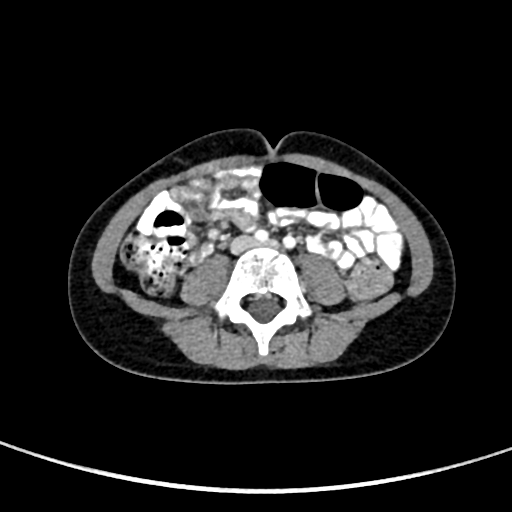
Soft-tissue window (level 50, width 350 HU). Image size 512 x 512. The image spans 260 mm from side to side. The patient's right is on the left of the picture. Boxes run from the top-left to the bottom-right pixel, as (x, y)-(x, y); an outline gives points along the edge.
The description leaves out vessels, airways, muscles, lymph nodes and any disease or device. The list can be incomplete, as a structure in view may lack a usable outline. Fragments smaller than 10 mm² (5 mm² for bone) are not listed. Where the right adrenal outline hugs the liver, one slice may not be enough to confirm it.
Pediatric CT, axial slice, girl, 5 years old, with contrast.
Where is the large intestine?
Outline (166, 209) (178, 210) (183, 214) (184, 231) (190, 250) (184, 271) (176, 277) (173, 292) (168, 297) (159, 298) (147, 294) (141, 288) (137, 274) (124, 266) (119, 252) (122, 242) (131, 231) (138, 230) (149, 236) (153, 231) (155, 218); outline (271, 160) (296, 162) (325, 172) (349, 176) (362, 186) (363, 200) (356, 208) (344, 212) (333, 212) (320, 207) (288, 209) (272, 206) (263, 199) (257, 188) (260, 169) (264, 163); (345, 256)-(394, 301).
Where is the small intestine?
Outline (250, 165) (258, 166) (255, 179) (259, 197) (256, 228) (251, 232) (243, 232) (230, 221) (219, 218) (210, 222) (196, 221) (193, 230) (199, 243) (206, 238) (210, 229) (219, 228) (221, 231) (213, 243) (213, 251) (198, 264) (188, 263) (192, 244) (187, 234) (186, 216) (180, 209) (166, 207) (160, 210) (151, 222) (149, 234) (137, 227) (140, 216) (159, 193) (219, 170); outline (367, 196) (387, 209) (399, 229) (403, 243) (397, 271) (381, 256) (372, 252) (357, 258) (348, 269) (342, 269) (327, 257) (308, 251) (306, 235) (317, 234) (320, 231) (317, 227) (303, 220) (275, 226) (266, 217) (270, 210) (346, 214) (357, 210).
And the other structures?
- Bones: outline (260, 248) (273, 249) (288, 258) (309, 309) (307, 315) (298, 314) (293, 323) (284, 324) (274, 332) (268, 341) (265, 355) (259, 352) (258, 342) (245, 323) (233, 322) (227, 314) (220, 315) (216, 308) (238, 260) (249, 251) with a hole (268, 289) (284, 297) (287, 305) (270, 322) (261, 324) (239, 306) (239, 300) (249, 292) (264, 293)
- Skin surface: outline (231, 128) (251, 129) (270, 138) (309, 131) (341, 140) (380, 164) (426, 207) (445, 235) (455, 271) (451, 314) (441, 335) (426, 352) (390, 371) (350, 379) (207, 384) (130, 373) (107, 362) (89, 347) (74, 323) (68, 300) (69, 261) (83, 225) (114, 191) (166, 154) (200, 136)